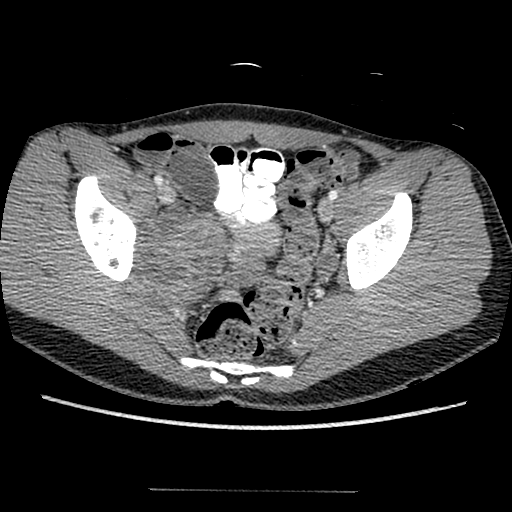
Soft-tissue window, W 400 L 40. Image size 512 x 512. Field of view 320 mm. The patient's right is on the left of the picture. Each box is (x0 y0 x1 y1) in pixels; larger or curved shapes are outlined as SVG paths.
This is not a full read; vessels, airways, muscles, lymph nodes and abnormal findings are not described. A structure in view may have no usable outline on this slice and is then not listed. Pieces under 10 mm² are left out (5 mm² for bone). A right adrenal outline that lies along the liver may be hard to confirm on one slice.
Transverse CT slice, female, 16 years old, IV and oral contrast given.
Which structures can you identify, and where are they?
Small intestine: outline M215 144H226L235 148H269L281 153L284 172L276 185L277 211L270 220L262 223H237L230 216L217 212L214 203L220 184L208 151V147Z
Large intestine: outline M161 131L193 140L206 151L217 179V194L211 204L199 206L192 203L162 174L138 161L134 155L137 143L144 137Z; outline M332 146H344L358 153L357 177L341 187L321 188L313 194L311 209L320 233L313 270L303 285V304L288 337L281 345L272 346L264 339L239 293L263 272L276 268L282 261L288 223L278 207L277 196L286 172V157L297 149Z
Rectum: outline M227 299L237 300L245 307L265 343L266 351L263 358L257 361L207 359L195 350L193 337L197 322L203 314Z
Uterus and cervix: (236 223 280 257)
Bones: outline M87 176L96 177L101 194L124 213L135 228L132 266L124 280L112 279L101 272L93 264L80 239L75 219V199L78 184Z; outline M182 358H193L207 362L212 361L218 364H221L223 362H234L239 364L242 363L246 365H251L255 368L290 366L292 368V373L287 377L277 376L267 370L236 374L230 373L214 366L197 365L190 367L182 363Z; (210 371 227 383); (242 377 259 384); outline M399 192L405 193L411 202L412 222L408 242L395 265L382 278L357 290L351 286L347 274V241L356 232L379 219L391 207L395 195Z
Skin surface: outline M220 102L300 110L381 136L437 144L468 161L486 181L510 231V297L494 340L455 365L393 393L342 407L303 412L252 409L229 403L197 407L147 401L84 379L24 346L12 331L1 298L0 232L1 213L12 178L30 138L57 124H116Z